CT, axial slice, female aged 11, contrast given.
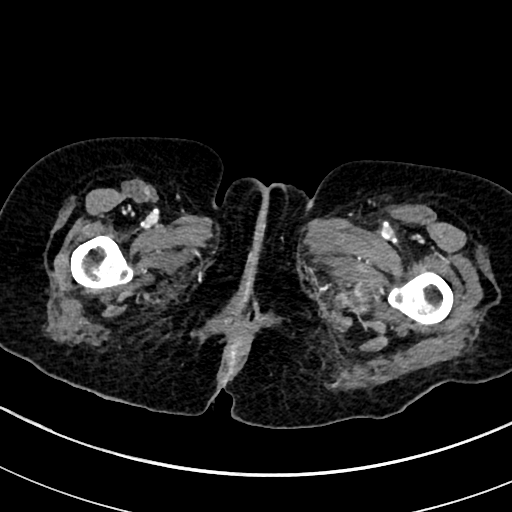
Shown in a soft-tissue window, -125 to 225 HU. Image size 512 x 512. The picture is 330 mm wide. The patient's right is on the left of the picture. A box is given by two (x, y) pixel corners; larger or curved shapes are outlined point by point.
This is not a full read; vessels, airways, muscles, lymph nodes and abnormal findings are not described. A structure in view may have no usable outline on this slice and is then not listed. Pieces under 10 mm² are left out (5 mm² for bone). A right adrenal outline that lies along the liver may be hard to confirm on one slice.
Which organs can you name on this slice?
Right proximal femur and left proximal femur.
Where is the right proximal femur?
Outline (99, 236) (110, 238) (119, 247) (132, 273) (131, 278) (127, 282) (93, 288) (79, 283) (74, 278) (71, 268) (73, 252) (82, 244); about 10.0 cm² on this slice.
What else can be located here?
- Left proximal femur: outline (424, 273) (432, 273) (439, 276) (448, 285) (453, 295) (448, 314) (442, 320) (435, 323) (417, 321) (399, 308) (391, 305) (388, 301) (388, 296) (392, 290) (402, 288) (416, 276); about 9.6 cm² on this slice
- Outer skin contour: outline (113, 136) (157, 136) (200, 142) (217, 154) (228, 180) (253, 178) (289, 184) (304, 191) (314, 189) (342, 164) (357, 160) (390, 160) (458, 170) (510, 190) (510, 375) (484, 383) (445, 383) (384, 419) (357, 419) (303, 429) (266, 429) (235, 421) (225, 399) (196, 415) (155, 413) (109, 401) (52, 379) (29, 363) (1, 350) (1, 202) (24, 173) (50, 152) (74, 142)